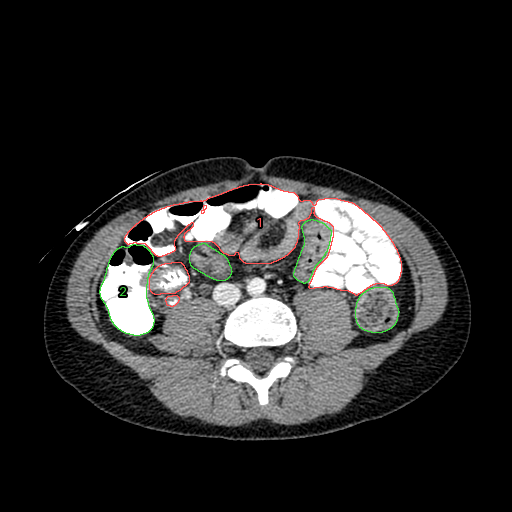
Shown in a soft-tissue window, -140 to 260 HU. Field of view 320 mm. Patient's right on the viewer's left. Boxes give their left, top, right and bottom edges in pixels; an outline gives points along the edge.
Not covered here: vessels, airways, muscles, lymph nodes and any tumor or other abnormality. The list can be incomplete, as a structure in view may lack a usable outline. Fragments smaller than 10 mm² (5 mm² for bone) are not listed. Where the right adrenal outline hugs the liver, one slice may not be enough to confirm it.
Axial CT image, male aged 11, with intravenous and oral contrast.
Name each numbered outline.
1: small intestine
2: large intestine
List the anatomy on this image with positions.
- Large intestine: outline (132, 244) (143, 245) (153, 256) (153, 265) (147, 278) (146, 297) (154, 322) (148, 332) (140, 335) (125, 333) (113, 324) (99, 293) (113, 252) (121, 246) (128, 247); outline (201, 243) (207, 244) (227, 258) (232, 271) (227, 279) (213, 279) (190, 265) (190, 251) (194, 246); outline (310, 219) (324, 223) (331, 230) (331, 235) (327, 251) (315, 266) (309, 280) (303, 283) (293, 276) (293, 272) (304, 244) (301, 226) (305, 221); outline (373, 287) (389, 288) (393, 292) (399, 311) (395, 324) (391, 328) (382, 332) (371, 332) (362, 329) (357, 324) (355, 318) (355, 307) (359, 296) (366, 290)
- Small intestine: outline (260, 183) (294, 192) (301, 201) (310, 200) (314, 205) (318, 199) (324, 198) (337, 198) (357, 205) (382, 227) (397, 249) (401, 261) (398, 281) (392, 285) (373, 284) (357, 295) (326, 286) (309, 288) (316, 267) (328, 254) (333, 236) (333, 227) (316, 217) (313, 207) (309, 217) (298, 223) (295, 247) (271, 263) (245, 263) (237, 252) (234, 255) (223, 253) (211, 241) (185, 241) (184, 233) (193, 225) (192, 222) (175, 239) (175, 250) (162, 256) (155, 255) (144, 243) (127, 244) (124, 241) (136, 223) (156, 210) (188, 201) (202, 201) (239, 186); outline (171, 262) (181, 262) (184, 265) (189, 275) (189, 282) (175, 293) (152, 293) (149, 289) (149, 277) (151, 273) (157, 266); left=165, top=295, right=179, bottom=306
- Skeleton: outline (287, 357) (292, 359) (290, 364) (290, 370) (284, 377) (276, 378) (271, 384) (267, 390) (268, 401) (266, 404) (263, 405) (259, 402) (258, 393) (249, 383) (245, 381) (237, 381) (227, 374) (221, 374) (221, 369) (226, 361) (229, 359) (235, 359) (242, 366) (249, 370) (256, 378) (262, 379) (267, 377) (271, 370) (277, 364) (280, 362) (285, 362) (285, 358); outline (263, 298) (277, 300) (290, 310) (296, 326) (293, 337) (278, 345) (255, 346) (238, 345) (227, 339) (224, 330) (230, 314) (247, 300)
- Outer skin contour: outline (222, 156) (252, 164) (281, 156) (304, 157) (333, 164) (377, 183) (420, 213) (450, 247) (461, 267) (469, 293) (469, 335) (461, 355) (447, 373) (416, 399) (382, 417) (322, 435) (266, 441) (180, 435) (135, 425) (101, 410) (67, 383) (52, 365) (46, 351) (44, 308) (57, 265) (79, 227) (156, 172)